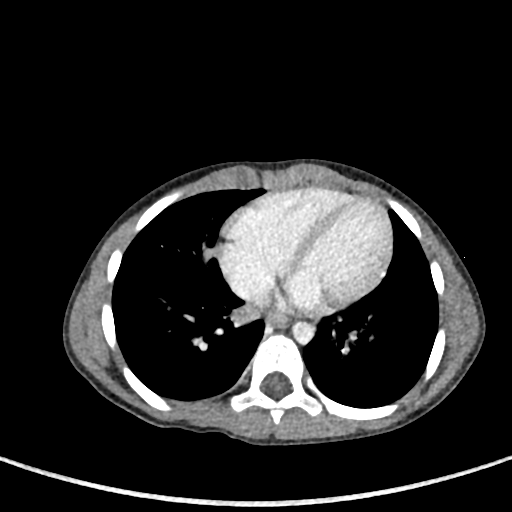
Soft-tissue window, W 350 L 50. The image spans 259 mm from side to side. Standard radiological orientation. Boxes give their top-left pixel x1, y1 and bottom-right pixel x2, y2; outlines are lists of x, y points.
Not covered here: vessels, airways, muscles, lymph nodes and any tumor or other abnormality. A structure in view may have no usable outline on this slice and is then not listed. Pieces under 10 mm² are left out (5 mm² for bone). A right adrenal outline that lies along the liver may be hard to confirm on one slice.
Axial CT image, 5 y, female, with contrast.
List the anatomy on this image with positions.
[{"structure": "right lung", "location": ["outline [221, 190, 256, 190, 258, 193, 223, 220, 212, 244, 206, 234, 199, 251, 192, 249, 191, 252, 206, 268, 214, 261, 227, 287, 241, 302, 221, 318, 235, 329, 260, 322, 263, 327, 261, 337, 239, 376, 223, 391, 195, 399, 161, 395, 132, 370, 118, 342, 112, 305, 116, 276, 128, 247, 160, 213, 193, 196] with a hole [158, 296, 169, 302, 175, 309, 168, 312, 165, 305, 157, 299] with a hole [183, 312, 194, 315, 197, 321, 193, 324, 185, 320, 180, 316] with a hole [219, 325, 225, 332, 222, 336, 213, 337, 211, 332] with a hole [201, 331, 210, 344, 206, 352, 192, 348, 189, 342]"], "area": "about 51.1 cm² on this slice"},
{"structure": "heart", "location": ["outline [302, 186, 333, 188, 367, 196, 386, 208, 392, 230, 391, 258, 381, 280, 349, 305, 313, 317, 263, 307, 238, 296, 226, 281, 216, 253, 220, 228, 236, 210, 271, 190]"], "area": "about 47.1 cm² on this slice"},
{"structure": "spinal canal", "location": ["outline [272, 372, 279, 372, 284, 374, 290, 382, 290, 390, 283, 397, 269, 397, 265, 394, 262, 389, 261, 385, 263, 379]"]},
{"structure": "esophagus", "location": ["outline [272, 312, 278, 312, 293, 317, 294, 321, 291, 329, 279, 329, 269, 325, 266, 321, 266, 318]"], "area": "about 1.0 cm² on this slice"},
{"structure": "left lung", "location": ["outline [392, 212, 415, 237, 427, 261, 437, 298, 437, 329, 423, 370, 402, 395, 382, 405, 355, 407, 329, 397, 316, 384, 304, 360, 304, 349, 326, 323, 329, 325, 328, 341, 340, 354, 340, 360, 359, 344, 362, 334, 369, 342, 376, 339, 376, 335, 368, 330, 374, 317, 372, 309, 359, 325, 342, 335, 338, 331, 342, 322, 372, 298, 388, 274, 394, 256]"], "area": "about 32.5 cm² on this slice"},
{"structure": "skeleton", "location": ["outline [105, 306, 108, 306, 110, 308, 113, 318, 115, 340, 112, 345, 107, 341, 102, 327, 102, 310]", "x1=108 y1=252 x2=121 y2=279", "outline [125, 370, 130, 371, 149, 390, 158, 396, 165, 403, 166, 408, 159, 409, 148, 403, 130, 385, 126, 379, 124, 373]", "outline [171, 195, 175, 195, 176, 197, 147, 223, 142, 227, 138, 228, 137, 224, 142, 215, 159, 200]", "outline [272, 336, 283, 336, 290, 340, 297, 349, 302, 364, 301, 384, 303, 390, 321, 406, 318, 413, 313, 415, 299, 406, 293, 406, 285, 408, 279, 419, 275, 421, 269, 408, 251, 405, 236, 410, 232, 406, 233, 398, 249, 389, 258, 349, 263, 342] with a hole [274, 370, 283, 372, 293, 386, 292, 392, 278, 402, 274, 402, 259, 389, 264, 376]", "outline [310, 380, 326, 398, 344, 406, 352, 408, 379, 408, 384, 406, 392, 406, 394, 408, 389, 414, 373, 419, 351, 419, 341, 417, 328, 410, 317, 394, 308, 385, 308, 381]", "x1=391 y1=202 x2=419 y2=235", "outline [440, 332, 443, 333, 444, 338, 443, 351, 435, 370, 429, 376, 427, 375, 428, 361, 436, 337]", "x1=431 y1=263 x2=443 y2=291"]},
{"structure": "outer skin contour", "location": ["outline [292, 159, 328, 160, 369, 172, 409, 197, 441, 229, 468, 271, 484, 314, 481, 347, 462, 379, 436, 406, 397, 429, 358, 442, 300, 448, 255, 445, 222, 435, 160, 427, 105, 398, 70, 361, 63, 341, 63, 322, 80, 273, 109, 227, 143, 196, 190, 171, 224, 162]"]}]